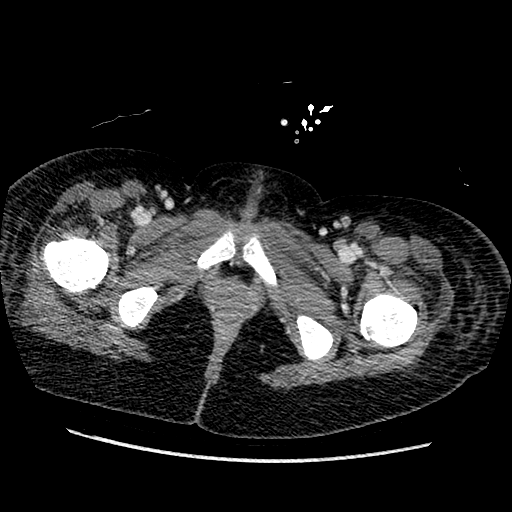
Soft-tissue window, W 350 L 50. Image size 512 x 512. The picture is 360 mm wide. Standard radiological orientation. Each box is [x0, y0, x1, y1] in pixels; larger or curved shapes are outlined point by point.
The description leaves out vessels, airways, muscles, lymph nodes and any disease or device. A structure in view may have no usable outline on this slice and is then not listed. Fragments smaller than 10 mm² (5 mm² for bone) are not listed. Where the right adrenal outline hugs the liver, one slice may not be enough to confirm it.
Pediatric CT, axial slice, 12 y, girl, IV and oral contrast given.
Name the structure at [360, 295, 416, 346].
Left proximal femur.
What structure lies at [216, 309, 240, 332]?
Rectum.
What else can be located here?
Right proximal femur: outline 71,239 91,242 105,252 107,268 97,285 81,290 71,290 57,283 50,275 45,262 46,248 54,242
Urinary bladder: [221, 279, 247, 305]
Other bones: [118, 287, 157, 326]; outline 228,233 230,233 232,236 234,249 233,254 227,259 223,259 206,268 200,267 198,265 198,259 200,256 220,238; outline 252,238 255,238 259,243 265,257 275,274 274,284 267,282 257,272 255,268 244,258 244,247; [297, 316, 332, 359]
Skin surface: outline 89,148 129,148 152,152 169,158 188,176 222,162 261,164 299,176 326,198 353,194 399,196 431,202 459,214 483,232 510,269 510,294 487,362 454,392 413,413 326,437 286,441 221,437 192,425 104,409 45,392 35,383 24,363 1,295 1,216 10,189 19,178 49,160